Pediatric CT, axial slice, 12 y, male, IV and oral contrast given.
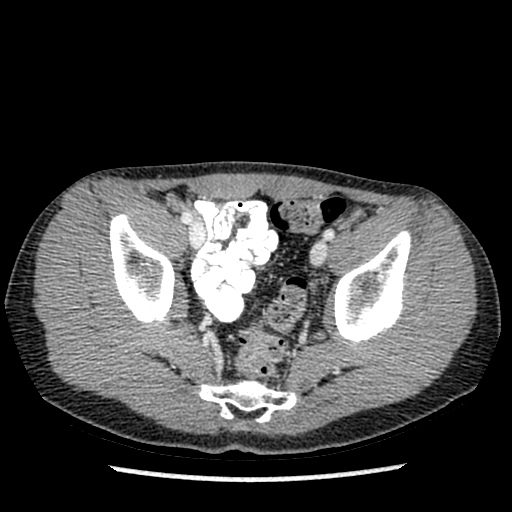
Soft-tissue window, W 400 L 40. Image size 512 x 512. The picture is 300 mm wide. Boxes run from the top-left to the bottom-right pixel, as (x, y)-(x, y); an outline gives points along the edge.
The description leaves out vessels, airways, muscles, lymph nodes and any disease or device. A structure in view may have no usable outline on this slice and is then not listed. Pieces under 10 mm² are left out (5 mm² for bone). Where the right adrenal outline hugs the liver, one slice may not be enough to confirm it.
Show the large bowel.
Outline (291, 274) (303, 276) (307, 280) (308, 302) (303, 316) (291, 332) (283, 360) (274, 365) (276, 375) (250, 379) (238, 374) (234, 369) (234, 361) (239, 351) (236, 332) (247, 328) (260, 317) (263, 306) (278, 294) (286, 278); outline (334, 194) (347, 198) (349, 206) (339, 220) (332, 224) (325, 224) (321, 233) (315, 237) (302, 238) (285, 235) (273, 228) (268, 221) (268, 208) (271, 203) (277, 200) (314, 199); area 23.8 cm².
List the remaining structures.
- Small bowel: outline (197, 199) (213, 202) (263, 201) (267, 204) (267, 224) (279, 235) (277, 247) (268, 261) (253, 267) (256, 275) (253, 287) (242, 294) (245, 308) (236, 320) (229, 323) (219, 320) (206, 307) (192, 282) (190, 266) (207, 236) (204, 218) (194, 204) with a hole (239, 212) (246, 212) (249, 221) (231, 238); area 24.6 cm²
- Bone: outline (120, 214) (126, 216) (130, 227) (146, 245) (165, 256) (171, 264) (174, 273) (172, 301) (161, 321) (153, 319) (144, 322) (138, 319) (117, 288) (111, 256) (110, 225); outline (245, 381) (253, 381) (268, 390) (286, 393) (279, 397) (273, 397) (270, 394) (265, 393) (261, 396) (264, 403) (281, 405) (287, 401) (287, 396) (290, 393) (295, 395) (296, 401) (289, 409) (275, 409) (269, 415) (270, 417) (267, 421) (259, 422) (257, 420) (268, 410) (267, 406) (247, 410) (242, 409) (229, 401) (225, 401) (224, 404) (232, 415) (231, 418) (226, 418) (221, 415) (222, 406) (219, 403) (205, 400) (199, 394) (203, 384) (208, 386) (226, 387) (237, 385); outline (402, 231) (409, 235) (410, 245) (402, 278) (402, 308) (398, 317) (389, 327) (366, 340) (355, 342) (345, 338) (339, 332) (334, 313) (335, 290) (339, 281) (348, 272) (376, 256)
- Body surface (skin): outline (220, 160) (315, 166) (375, 180) (411, 184) (438, 196) (469, 228) (483, 248) (497, 286) (499, 331) (487, 363) (472, 389) (439, 411) (390, 433) (344, 447) (281, 456) (238, 452) (205, 454) (145, 445) (88, 425) (51, 404) (39, 391) (22, 359) (5, 305) (6, 287) (14, 262) (34, 221) (66, 188) (100, 170)